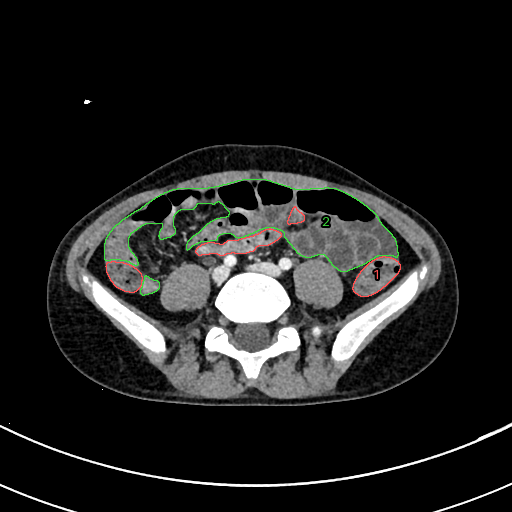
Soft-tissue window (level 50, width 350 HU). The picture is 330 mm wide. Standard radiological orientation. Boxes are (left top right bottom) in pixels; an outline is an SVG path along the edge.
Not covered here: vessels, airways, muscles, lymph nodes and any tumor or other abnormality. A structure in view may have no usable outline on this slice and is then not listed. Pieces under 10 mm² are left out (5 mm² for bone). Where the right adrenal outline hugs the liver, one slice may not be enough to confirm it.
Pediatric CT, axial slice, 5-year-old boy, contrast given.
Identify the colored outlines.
1: large intestine
2: small intestine
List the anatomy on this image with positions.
- Small intestine: outline M242 179H266L295 189L328 187L341 190L376 214L395 238L398 255H378L362 265L340 271L323 254L300 255L284 233L273 227L238 238L223 233L216 240L201 241L187 250V241L207 223L228 215L229 212L218 201L214 204L198 203L193 209L179 210L173 217L175 233L170 237L159 238L161 223H146L132 232L128 246L137 259V265L125 260L104 259L105 239L112 228L160 194L177 188H207Z; outline M145 275L154 280H157L159 282V288L152 293L142 295L140 293V289Z
- Large intestine: outline M111 261L129 264L141 273V285L136 291H124L113 284L106 272L105 266L107 262Z; outline M269 228L280 232L281 236L268 245L257 246L253 251L246 253L232 252L224 255H219L216 253L198 255L195 252L198 246L207 242L222 244L227 240H237L252 236Z; (287 206 304 224); outline M382 256L390 257L398 261L400 264V269L398 273L385 286L371 295L360 296L355 293L352 287L360 271L369 262Z
- Bones: outline M94 282H96L123 306L153 326L163 338L164 350L157 352L146 347L118 320L102 308L95 300L93 295L92 284Z; outline M213 327L221 328L227 334L228 342L237 350L249 353L259 352L273 345L277 341L279 331L285 327H292L297 332L299 344L294 350L284 351L267 358L261 365L257 376L254 378L248 377L241 363L237 359L218 351H211L206 347V336Z; outline M249 273L269 276L283 288L289 299V305L275 319L252 322L234 321L216 306V299L226 284L237 276Z; outline M414 272L417 275V288L413 296L375 326L349 357L342 360L335 359L332 355V349L340 331L349 322L390 296Z
- Skin surface: outline M218 144L289 146L327 158L417 212L439 233L455 268L457 315L447 343L424 369L391 389L358 399L309 405H194L152 401L119 393L93 381L66 358L52 334L46 306L50 265L62 239L90 211L146 174L188 152Z